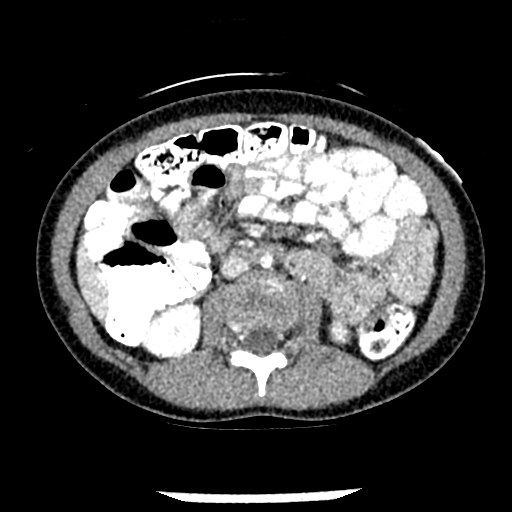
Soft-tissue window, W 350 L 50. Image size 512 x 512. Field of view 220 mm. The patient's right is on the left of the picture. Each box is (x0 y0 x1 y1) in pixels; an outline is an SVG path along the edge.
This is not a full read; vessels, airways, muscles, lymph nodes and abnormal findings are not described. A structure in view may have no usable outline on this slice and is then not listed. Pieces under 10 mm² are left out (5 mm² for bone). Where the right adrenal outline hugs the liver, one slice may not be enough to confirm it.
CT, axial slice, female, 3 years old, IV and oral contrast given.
On this slice:
Liver at outline M80 235L82 236L83 243L91 261L103 279L105 287L106 307L105 315L101 322L94 316L86 304L80 292L76 278V249Z. Small intestine: outline M351 145L372 149L391 160L399 174L405 173L415 181L428 202L425 217L437 226L440 240L435 254L436 276L428 297L418 306L389 300L373 308L354 327L332 319L323 296L284 267L289 250L295 247L323 251L340 266L350 263L336 242L315 226L238 220L236 225L241 234L231 242L214 268L160 253L132 237H124L94 261L86 247L82 219L111 178L128 163L145 179L149 197L158 202L173 188H187L190 173L202 163L222 169L230 164L243 167L251 161L271 158L286 151L291 154L319 152L332 161L340 162L345 158L344 148Z. Large intestine at outline M125 238H131L159 254L209 267L214 280L204 292L155 314L144 325L137 346L125 345L106 331L104 321L108 292L104 276L96 264L103 254Z; outline M256 122L301 124L319 130L343 149L344 158L333 160L316 150L296 153L285 150L270 157L252 159L241 166L230 163L222 168L211 162H202L189 172L187 187H171L158 200L151 197L147 179L134 165V157L139 152L170 138L222 125L238 124L245 128Z; outline M390 302H398L411 307L416 313V323L407 339L391 355L379 361H371L359 347V327L370 313Z. Right kidney at (142 302 201 357). The duodenum is at (228 241 286 264). Left kidney at (327 321 352 345). The bones are at outline M237 350L249 352L258 357H265L272 353L280 352L286 359L287 362L283 367H275L269 373L265 382V393L262 396L258 394V381L254 372L248 367L236 366L231 362L232 353Z. Skin surface at outline M257 86L331 96L363 106L393 121L428 144L450 165L477 217L485 271L481 301L469 331L452 356L434 374L377 409L319 421L255 418L200 423L159 415L121 399L91 376L62 342L44 309L36 273L38 231L52 193L71 166L108 132L146 110L205 92Z.